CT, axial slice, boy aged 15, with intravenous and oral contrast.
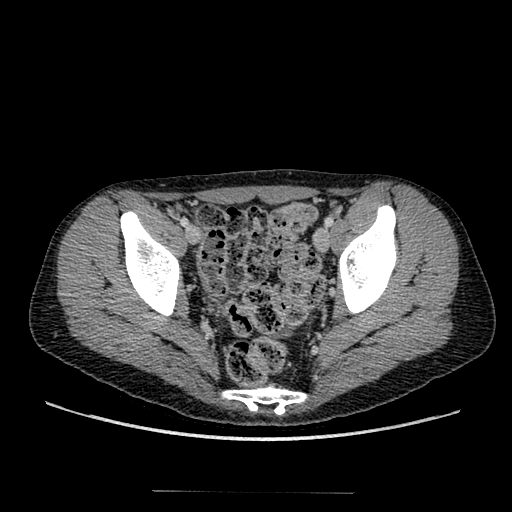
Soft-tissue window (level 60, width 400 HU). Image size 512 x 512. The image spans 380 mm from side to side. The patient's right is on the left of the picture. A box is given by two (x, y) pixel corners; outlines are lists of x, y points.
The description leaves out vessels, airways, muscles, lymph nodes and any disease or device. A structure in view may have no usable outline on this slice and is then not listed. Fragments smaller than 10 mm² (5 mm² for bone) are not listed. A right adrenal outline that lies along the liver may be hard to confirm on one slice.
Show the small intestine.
Outline (202, 204) (217, 204) (224, 209) (231, 205) (246, 209) (256, 204) (266, 211) (268, 270) (264, 280) (245, 284) (238, 294) (218, 300) (206, 292) (197, 269) (197, 254) (204, 230) (194, 218) (195, 209); 32.4 cm².
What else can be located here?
- Large intestine: outline (291, 201) (310, 204) (318, 210) (316, 220) (299, 238) (323, 259) (322, 273) (327, 279) (325, 295) (304, 321) (288, 333) (271, 335) (253, 329) (240, 336) (229, 329) (222, 305) (229, 299) (240, 299) (246, 287) (266, 281) (274, 285) (280, 279) (270, 258) (273, 247) (269, 239) (274, 231) (269, 224) (269, 213); 42.0 cm²
- Rectum: (225, 337)-(287, 386); 13.3 cm²
- Bones: outline (128, 211) (137, 216) (150, 236) (164, 246) (178, 262) (179, 278) (176, 298) (169, 315) (155, 310) (140, 297) (128, 275) (124, 236) (120, 224) (122, 215); outline (267, 387) (285, 389) (292, 392) (301, 392) (305, 394) (306, 397) (303, 401) (286, 404) (284, 406) (284, 412) (281, 414) (277, 414) (274, 410) (279, 405) (279, 403) (276, 401) (271, 403) (261, 403) (255, 401) (254, 403) (257, 406) (257, 409) (255, 411) (252, 411) (244, 402) (238, 399) (228, 399) (222, 394) (227, 390) (251, 390) with a hole (233, 393) (243, 393) (250, 395) (251, 397) (243, 398) (240, 396) (235, 396) (232, 394) with a hole (282, 394) (289, 394) (295, 397) (293, 399) (285, 400) (280, 397); outline (383, 205) (388, 205) (395, 215) (393, 228) (395, 264) (381, 295) (365, 309) (351, 312) (343, 295) (339, 259) (349, 243) (373, 224) (378, 208)
- Skin surface: outline (280, 168) (337, 175) (384, 174) (413, 182) (444, 200) (463, 224) (491, 294) (495, 326) (487, 348) (463, 367) (374, 409) (299, 429) (246, 430) (189, 419) (131, 397) (61, 362) (37, 344) (30, 330) (29, 310) (46, 251) (62, 220) (86, 198) (106, 186) (129, 180)